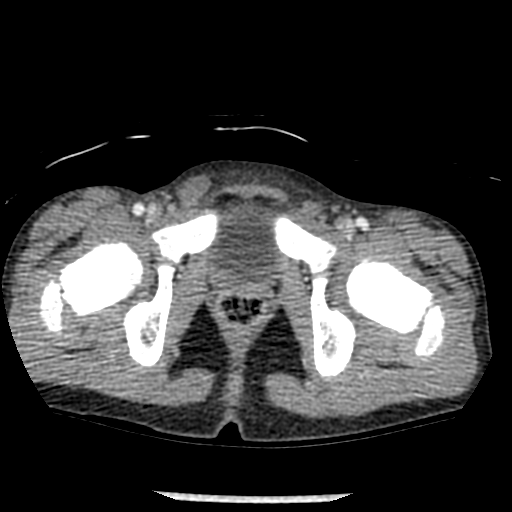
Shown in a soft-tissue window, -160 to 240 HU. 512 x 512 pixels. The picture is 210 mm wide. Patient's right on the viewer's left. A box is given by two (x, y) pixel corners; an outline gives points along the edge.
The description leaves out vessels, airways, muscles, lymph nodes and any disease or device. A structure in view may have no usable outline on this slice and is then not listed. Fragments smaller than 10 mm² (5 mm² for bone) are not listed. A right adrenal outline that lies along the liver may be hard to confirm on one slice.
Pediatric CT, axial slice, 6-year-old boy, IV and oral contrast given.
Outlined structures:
Urinary bladder at outline (241, 209) (261, 212) (267, 216) (277, 250) (278, 270) (275, 278) (259, 288) (223, 288) (211, 280) (208, 271) (212, 248) (226, 215); 7.6 cm². Rectum at (214, 291)-(267, 339); 3.1 cm². Right proximal femur: (42, 282)-(61, 331); outline (114, 243) (123, 244) (136, 254) (141, 264) (139, 280) (119, 300) (88, 313) (76, 312) (66, 298) (57, 276) (95, 248); 8.2 cm². The left proximal femur is at outline (370, 261) (388, 264) (430, 293) (431, 300) (425, 311) (438, 306) (444, 321) (442, 339) (431, 355) (421, 356) (415, 352) (424, 326) (425, 313) (412, 329) (401, 332) (360, 314) (351, 305) (347, 290) (348, 278) (355, 267); 8.6 cm². Other bones at (59, 289)-(64, 297); outline (161, 265) (168, 265) (173, 268) (171, 301) (161, 354) (154, 364) (145, 366) (130, 355) (123, 323) (126, 314) (132, 307) (140, 302) (149, 302) (155, 296) (159, 285) (158, 268); outline (207, 214) (213, 214) (216, 217) (216, 230) (209, 245) (198, 252) (185, 252) (177, 262) (161, 253) (159, 244) (152, 236) (155, 232) (170, 226) (185, 223); outline (279, 218) (287, 218) (308, 233) (327, 242) (335, 248) (335, 252) (329, 259) (325, 268) (321, 271) (313, 272) (310, 265) (303, 259) (290, 257) (279, 248) (275, 230) (276, 222); outline (317, 277) (323, 277) (327, 280) (323, 293) (327, 307) (344, 315) (351, 322) (355, 333) (349, 360) (340, 372) (331, 376) (323, 376) (316, 369) (313, 357) (313, 327) (310, 301) (313, 280). Skin surface at outline (218, 160) (259, 161) (285, 166) (351, 198) (414, 208) (436, 216) (458, 230) (471, 246) (481, 269) (490, 332) (486, 364) (466, 399) (447, 413) (394, 427) (329, 439) (271, 443) (252, 441) (232, 433) (207, 438) (180, 437) (108, 419) (73, 417) (52, 407) (33, 381) (1, 306) (4, 302) (1, 260) (24, 222) (45, 202) (70, 190) (95, 185) (153, 188) (194, 166).